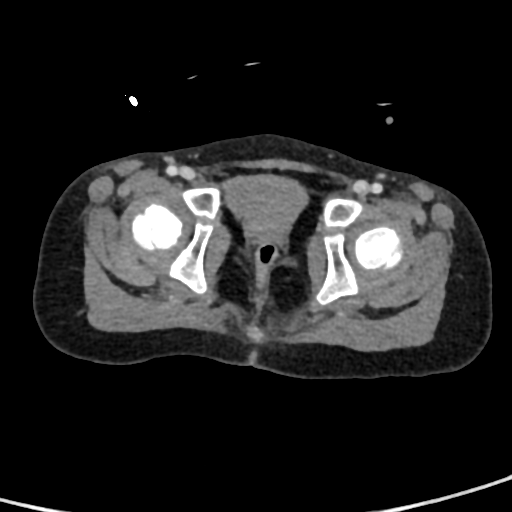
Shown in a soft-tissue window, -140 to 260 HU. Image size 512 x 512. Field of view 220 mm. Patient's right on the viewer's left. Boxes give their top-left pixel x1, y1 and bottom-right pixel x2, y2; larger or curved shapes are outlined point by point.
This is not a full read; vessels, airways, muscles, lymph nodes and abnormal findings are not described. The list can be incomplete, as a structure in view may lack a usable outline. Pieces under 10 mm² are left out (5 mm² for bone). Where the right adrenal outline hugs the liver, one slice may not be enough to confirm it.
CT, axial slice, girl, 4 years old, contrast given.
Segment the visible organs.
[{"structure": "head of the right femur", "location": ["x1=132 y1=203 x2=182 y2=251"]},
{"structure": "bladder", "location": ["outline [247, 175, 275, 175, 291, 178, 299, 182, 305, 189, 307, 203, 288, 225, 247, 225, 234, 210, 225, 186, 227, 180]"]},
{"structure": "uterus with cervix", "location": ["x1=252 y1=226 x2=286 y2=246"]},
{"structure": "rectum", "location": ["x1=254 y1=242 x2=277 y2=278"]},
{"structure": "head of the left femur", "location": ["x1=354 y1=226 x2=403 y2=270"]},
{"structure": "remaining bones", "location": ["outline [198, 223, 203, 226, 210, 225, 212, 227, 203, 251, 202, 269, 206, 288, 202, 293, 198, 293, 181, 280, 170, 275, 171, 265, 194, 238, 195, 227]", "x1=183 y1=188 x2=219 y2=218", "outline [338, 234, 343, 236, 343, 255, 354, 274, 357, 291, 354, 294, 341, 295, 322, 304, 317, 299, 317, 295, 324, 284, 328, 272, 328, 254, 324, 238, 332, 237]", "x1=324 y1=199 x2=361 y2=226"]},
{"structure": "body surface (skin)", "location": ["outline [252, 134, 279, 134, 325, 146, 372, 164, 418, 176, 456, 196, 475, 220, 491, 266, 493, 317, 482, 349, 467, 364, 445, 373, 373, 379, 304, 379, 186, 355, 125, 365, 96, 363, 55, 347, 38, 324, 33, 296, 42, 236, 62, 193, 89, 168, 115, 158]"]}]